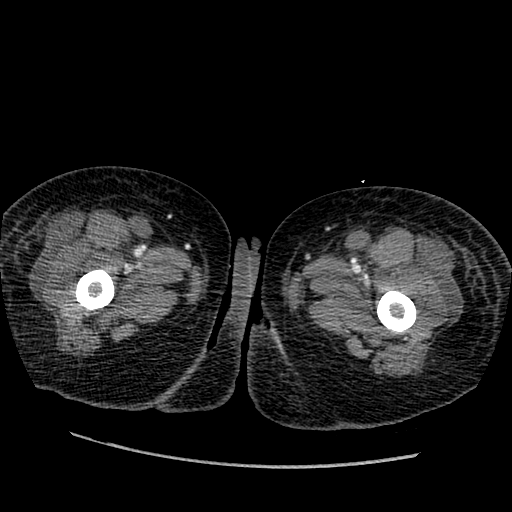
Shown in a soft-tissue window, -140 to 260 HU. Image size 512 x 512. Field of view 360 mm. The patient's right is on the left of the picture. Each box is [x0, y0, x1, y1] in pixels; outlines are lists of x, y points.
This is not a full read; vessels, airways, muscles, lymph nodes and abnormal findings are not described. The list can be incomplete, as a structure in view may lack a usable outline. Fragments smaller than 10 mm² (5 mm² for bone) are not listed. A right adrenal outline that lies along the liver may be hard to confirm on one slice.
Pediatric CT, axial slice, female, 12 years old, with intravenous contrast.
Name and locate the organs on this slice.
Right proximal femur: outline 97,269 102,269 109,275 113,282 114,294 110,301 104,306 92,310 79,303 76,298 76,286 79,280 84,275 90,271. Left proximal femur: outline 391,290 407,296 412,301 415,307 415,320 411,325 404,329 391,328 383,324 379,320 377,312 378,305 383,295. The skin surface is at outline 94,166 140,168 174,178 203,195 232,234 244,239 264,240 289,214 305,203 325,194 360,186 410,188 455,204 483,225 511,264 510,295 495,344 479,379 455,401 401,423 373,429 326,431 295,429 270,420 256,408 243,385 239,385 221,405 191,412 105,409 41,388 32,379 20,354 1,295 1,218 17,199 42,182 72,170.